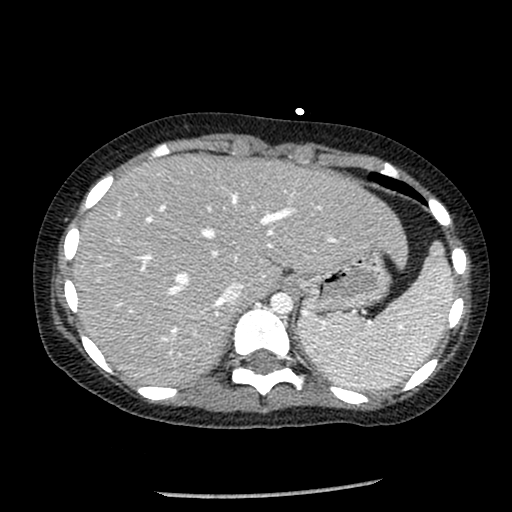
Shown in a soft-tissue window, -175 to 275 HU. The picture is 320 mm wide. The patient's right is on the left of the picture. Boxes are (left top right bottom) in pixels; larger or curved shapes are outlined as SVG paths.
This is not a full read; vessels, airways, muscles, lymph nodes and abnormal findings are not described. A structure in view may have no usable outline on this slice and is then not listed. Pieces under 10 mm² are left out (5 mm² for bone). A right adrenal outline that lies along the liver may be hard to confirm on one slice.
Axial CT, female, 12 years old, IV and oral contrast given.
Outlined structures:
| Structure | Location |
|---|---|
| Liver | outline M183 153L286 160L356 181L400 220L407 242L403 270L377 248L362 251L317 273L300 274L285 269L272 292L248 305L237 316L227 332L219 359L204 376L180 387L134 382L103 354L82 321L74 275L79 236L88 215L122 175L151 159Z |
| Spinal canal | outline M261 348L275 352L280 358L279 367L276 370L267 374H258L252 371L245 359L247 354Z |
| Esophagus | outline M284 274H296L302 276L305 278L306 284L300 291L296 293L290 290L281 289L278 286L280 278Z |
| Spleen | outline M436 239L441 240L451 269L453 299L443 332L429 356L404 382L380 391L358 392L325 380L302 347L297 332L298 317L305 313L332 316L357 312L372 320L417 279Z |
| Stomach | outline M368 250H378L381 253L391 275V288L384 299L363 308H345L322 313L300 310L301 295L309 277L331 270Z |
| Left lung | outline M374 174L386 176L388 178H392L394 180L406 184L413 189L418 194L419 197L416 198L396 189H392L390 187L383 185L374 179Z |
| Bones | outline M72 228L77 229L79 235L76 251L73 257L67 259L64 254V241L66 235Z; outline M67 280H69L74 285L76 291V311H73L70 308L64 295V285Z; outline M82 336L87 337L94 343L104 357L105 362L111 370L110 372L106 371L99 366L90 357L83 346Z; outline M108 176H111L112 178V183L109 188L96 203L91 207L85 208L86 199L91 189L98 182Z; outline M148 386L173 388L176 390V392L171 397L159 400H152L143 396L138 391L139 388Z; (153 144 169 156); outline M238 368L249 369L255 374L261 375H266L275 370L289 368L294 374L302 379L301 388L298 389L293 383L288 381H279L274 384L269 391L262 394L252 385L248 383H237L232 379L233 371Z; outline M256 303L260 304L259 308L261 310L264 307L268 309L272 308L274 310L273 313L280 317V321L282 323L285 321L284 329L288 339V350L285 355L289 359L286 357H279L276 353L264 347L255 349L245 355L236 351L234 336L237 324L244 314L255 308Z; outline M333 386L360 393L366 397L367 401H363L359 404L345 402L337 397L330 389Z; (381 163 397 176); outline M432 359H435L437 361L432 372L417 385L405 390V385L411 376L424 364Z; outline M431 199L438 202L447 212L450 219L448 224L444 225L440 223L432 213L429 206V201Z; outline M458 298H460L463 302L462 313L458 322L454 326L450 327L448 320L450 309L452 304Z; outline M456 248L462 250L466 258V265L463 273H458L453 265L452 252Z |
| Skin surface | outline M192 112H228L268 118L305 117L369 130L420 155L462 194L485 241L489 295L471 354L455 382L434 405L412 419L390 425L328 423L252 429L191 427L128 413L81 386L51 359L36 321L32 270L38 233L54 196L67 178L109 141L148 122Z |